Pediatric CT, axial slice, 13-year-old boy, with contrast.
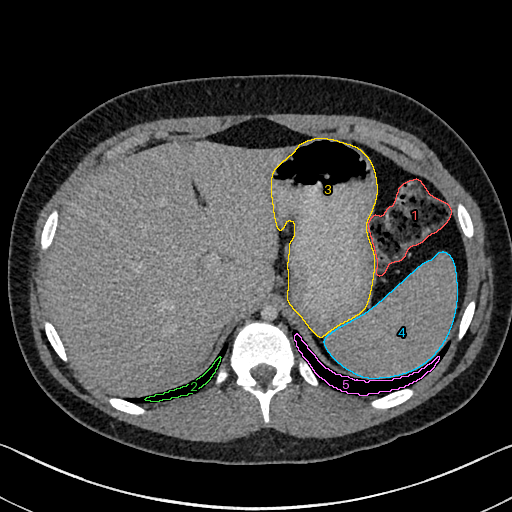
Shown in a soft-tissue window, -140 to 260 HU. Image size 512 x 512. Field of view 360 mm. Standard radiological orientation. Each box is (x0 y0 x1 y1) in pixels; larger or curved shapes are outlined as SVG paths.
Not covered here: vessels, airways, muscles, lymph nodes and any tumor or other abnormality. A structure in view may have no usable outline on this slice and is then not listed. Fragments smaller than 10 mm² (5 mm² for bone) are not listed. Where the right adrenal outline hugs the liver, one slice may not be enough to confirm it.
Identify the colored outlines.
1: large bowel
2: right lung
3: stomach
4: spleen
5: left lung
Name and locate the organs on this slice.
The liver is at outline M192 140L250 149L293 148L273 168L269 178L270 206L277 236L272 263L273 284L264 295L239 310L225 324L205 362L191 377L155 393L119 395L90 383L73 367L64 342L40 299L41 261L54 241L64 207L89 179L145 150Z. Right lung: outline M219 356L221 357L215 372L210 379L196 391L189 393L187 395H181L178 397H172L170 399H163L159 401H150L144 399L146 397L153 396L155 394H162L169 390H173L193 382L201 376Z. Vertebral canal: (250 364 276 384). Stomach at outline M314 138L333 139L360 149L373 166L377 184L375 203L366 223L374 254L367 304L359 314L322 337L308 327L287 300V262L294 224L289 220L281 230L277 228L271 197L274 169L299 144Z. The left lung is at outline M296 333L326 368L336 374L348 376L355 380H364L366 382L369 380H391L417 372L437 356H439V359L430 371L404 387L392 389L390 391L369 393L367 395L347 393L329 385L314 372L296 346L294 340V335Z. Spleen: outline M442 251L450 255L455 266L457 301L449 332L435 354L419 367L390 377H362L338 363L327 351L323 342L325 337L366 312L418 266Z. Large bowel: outline M416 178L431 195L449 205L450 217L436 232L411 246L401 260L390 263L385 272L379 276L376 274L377 259L368 222L373 215H382L393 204L398 188L403 183Z. Bone: (41 212 57 247); outline M46 323L51 324L56 331L64 348L66 357L65 359H63L57 353L48 339L45 329Z; outline M113 398L124 400L134 404L141 408L143 412L138 414H132L119 410L111 404L110 400Z; (218 372 226 381); outline M252 323H265L279 329L288 340L293 357V363L289 369L291 380L270 398L267 421L264 419L257 397L237 383L238 375L232 366L236 338L246 326Z with a hole M261 362L270 364L277 369L272 381L277 387L265 393L250 387L255 384V381L249 374V369Z; outline M301 363L306 364L309 368L317 382L315 385L308 382L301 373Z; outline M405 389L410 390L412 394L405 401L397 405L387 408H378L372 404L375 400Z; (458 205 473 236); outline M471 302H473L474 304L473 315L465 332L460 337V323L466 308Z. Body surface (skin): outline M258 74L335 76L383 86L419 102L461 137L489 178L510 226V331L488 376L464 405L419 431L383 445L328 461L268 462L260 465L187 461L148 453L114 441L76 421L46 394L32 375L18 344L8 297V252L14 216L28 180L49 147L72 124L104 102L153 84Z.